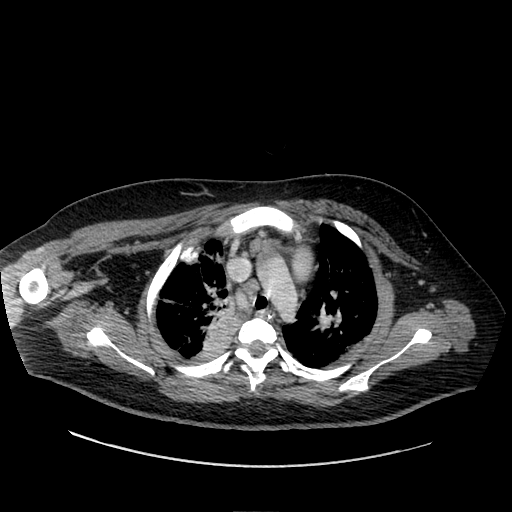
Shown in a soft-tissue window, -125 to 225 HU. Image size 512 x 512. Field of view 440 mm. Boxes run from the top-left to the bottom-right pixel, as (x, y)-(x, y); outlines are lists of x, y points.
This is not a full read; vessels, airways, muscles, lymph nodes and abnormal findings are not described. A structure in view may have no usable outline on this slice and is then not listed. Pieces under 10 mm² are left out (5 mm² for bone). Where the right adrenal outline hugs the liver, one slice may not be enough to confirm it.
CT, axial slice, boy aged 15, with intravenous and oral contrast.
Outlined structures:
| Organ or tissue | Where |
|---|---|
| Right lung | outline (205, 257) (223, 269) (225, 281) (221, 285) (218, 285) (215, 280) (209, 284) (204, 281) (202, 283) (207, 299) (201, 304) (201, 310) (208, 321) (199, 327) (202, 337) (199, 350) (187, 357) (178, 348) (171, 347) (163, 337) (158, 327) (156, 310) (161, 301) (166, 304) (174, 303) (172, 299) (160, 294) (174, 269) (181, 263) (187, 266) (199, 264) (201, 258); (205, 240)-(220, 253); 30.6 cm² |
| Spinal canal | (248, 340)-(265, 355) |
| Esophagus | (259, 309)-(275, 322); 1.2 cm² |
| Left lung | outline (323, 224) (350, 240) (365, 256) (373, 277) (377, 310) (366, 335) (347, 346) (336, 359) (311, 367) (288, 349) (282, 328) (297, 320) (298, 310) (312, 289) (320, 265) (319, 232) with a hole (332, 290) (337, 293) (335, 299) (330, 294) with a hole (323, 304) (327, 312) (334, 313) (338, 309) (342, 314) (341, 323) (325, 332) (315, 327) (315, 316); 56.1 cm² |
| Bones | (19, 268)-(48, 303); outline (95, 327) (99, 327) (120, 352) (151, 368) (153, 373) (152, 374) (127, 360) (115, 348) (110, 345) (93, 345) (90, 343) (87, 338) (87, 333); outline (178, 245) (180, 246) (180, 249) (176, 262) (155, 294) (150, 310) (148, 312) (147, 295) (152, 280) (161, 265); outline (225, 353) (228, 353) (228, 355) (222, 363) (219, 370) (215, 373) (209, 373) (202, 376) (189, 376) (178, 369) (179, 367) (198, 366) (210, 362); (224, 363)-(230, 370); (231, 207)-(292, 232); outline (278, 346) (298, 363) (307, 368) (327, 371) (344, 366) (348, 367) (335, 377) (325, 380) (306, 378) (290, 370) (284, 370) (281, 363) (284, 363) (285, 360) (278, 351) (276, 356) (265, 365) (262, 371) (265, 377) (263, 380) (257, 383) (252, 389) (248, 375) (242, 368) (242, 366) (246, 363) (236, 355) (236, 350) (238, 348) (244, 348) (251, 357) (256, 359) (261, 358) (271, 348) (276, 350); (238, 318)-(275, 343); outline (335, 222) (340, 222) (349, 227) (358, 237) (359, 244) (342, 233) (336, 227) (334, 223); outline (378, 364) (379, 365) (368, 376) (367, 387) (365, 389) (340, 389) (341, 385) (351, 378) (367, 371); outline (421, 328) (426, 329) (431, 333) (430, 338) (425, 343) (413, 343) (393, 359) (381, 363) (384, 360) (388, 360) (400, 352) (411, 341) (414, 334) |
| Skin surface | outline (315, 174) (364, 176) (401, 191) (426, 212) (494, 292) (503, 309) (503, 318) (491, 355) (471, 389) (376, 425) (240, 431) (133, 415) (36, 377) (27, 369) (16, 345) (1, 293) (0, 248) (36, 228) (65, 206) (127, 184) (164, 178) (281, 180) |